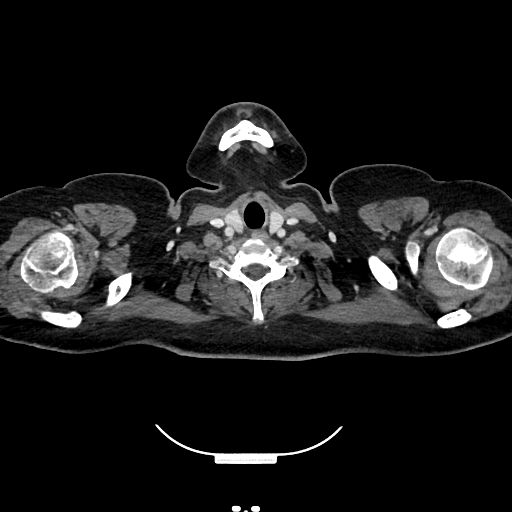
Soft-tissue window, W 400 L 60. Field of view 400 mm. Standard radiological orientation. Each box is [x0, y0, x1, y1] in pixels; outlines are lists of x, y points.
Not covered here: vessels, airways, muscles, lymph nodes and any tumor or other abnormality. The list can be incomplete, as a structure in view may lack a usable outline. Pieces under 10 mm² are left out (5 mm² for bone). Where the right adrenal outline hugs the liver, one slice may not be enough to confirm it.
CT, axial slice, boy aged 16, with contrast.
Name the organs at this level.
Spinal canal and esophagus.
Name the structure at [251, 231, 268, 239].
Esophagus.
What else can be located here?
Spinal canal: [247, 263, 264, 279]
Bones: [21, 232, 77, 291]; [42, 312, 80, 327]; [108, 274, 131, 305]; outline 267,249 275,254 275,259 278,263 280,264 286,257 290,256 294,258 295,264 288,267 280,278 269,281 262,288 259,295 259,301 263,317 258,319 254,317 252,294 249,288 243,282 228,276 219,268 218,263 225,260 231,265 235,260 235,256 240,251 246,254 251,252 263,253 with a hole 251,262 258,262 267,265 270,268 270,271 256,281 251,280 240,271 242,266; outline 243,120 247,120 255,126 265,130 272,140 272,145 267,147 257,141 243,139 233,143 226,149 220,149 219,143 224,133; [244, 240, 262, 246]; outline 373,256 386,265 392,272 396,280 396,287 394,289 389,289 383,286 374,276 369,264 369,260; [406, 246, 419, 271]; outline 460,228 477,234 491,253 491,270 487,280 483,285 475,289 468,289 461,284 449,281 438,267 436,255 438,244 446,234; [438, 310, 469, 327]
Skin surface: outline 238,102 260,104 281,119 305,154 301,178 320,192 327,190 337,176 352,168 368,164 400,164 421,170 438,180 483,182 510,195 511,336 447,355 410,357 345,352 300,361 190,357 152,345 132,344 91,353 64,353 0,338 1,196 35,186 63,186 85,176 106,172 146,176 178,195 193,184 188,171 188,157 204,127 218,110